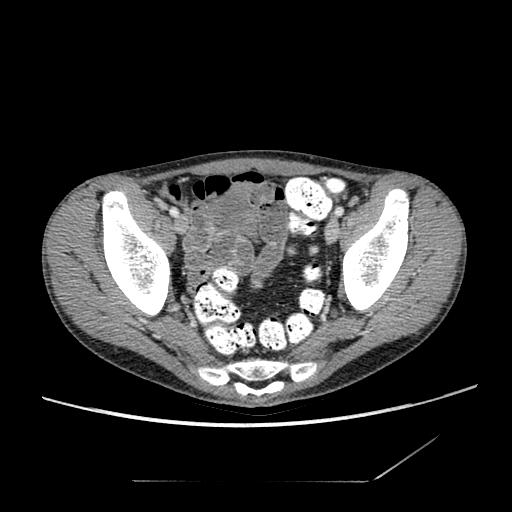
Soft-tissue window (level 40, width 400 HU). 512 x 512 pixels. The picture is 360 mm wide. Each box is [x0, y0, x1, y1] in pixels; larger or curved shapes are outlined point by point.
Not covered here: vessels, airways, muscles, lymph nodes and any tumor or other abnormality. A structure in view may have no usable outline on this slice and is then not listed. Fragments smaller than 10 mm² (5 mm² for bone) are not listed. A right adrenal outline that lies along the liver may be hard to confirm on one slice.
Transverse CT slice, boy aged 14, with intravenous and oral contrast.
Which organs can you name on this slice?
Small bowel, large bowel and bladder.
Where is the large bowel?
Outline 315,258 322,263 326,295 313,329 305,338 280,351 252,346 229,355 219,353 210,345 196,316 192,295 196,286 209,280 218,266 228,266 240,277 230,298 241,314 237,321 251,322 257,328 268,314 274,314 285,322 293,312 300,311 298,298 305,284 302,268; outline 296,175 315,180 325,175 331,175 348,183 343,200 319,223 316,234 311,239 297,238 288,229 290,209 285,196 286,182 290,177; [285, 243, 297, 257]; [308, 245, 319, 255].
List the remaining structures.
Small bowel: outline 246,171 260,172 283,187 288,214 281,257 259,288 253,285 248,273 241,275 228,263 217,264 205,279 191,286 186,278 182,246 189,221 177,205 158,193 159,186 183,176 231,175
Bladder: [215, 194, 249, 229]
Bone: outline 111,191 120,191 125,196 129,212 138,227 163,250 167,258 168,291 163,305 155,314 147,314 130,301 112,277 106,262 102,212 104,197; [199, 368, 228, 385]; [227, 360, 315, 381]; outline 273,382 282,382 283,386 277,391 271,393 266,392 259,395 254,393 247,393 244,395 237,391 235,386 235,384 241,383 254,390 260,390; outline 394,189 402,190 408,203 406,250 390,284 369,307 360,310 351,304 345,292 343,258 352,244 377,223 385,199
Body surface (skin): outline 230,150 305,152 411,172 439,187 461,217 467,253 461,286 437,328 403,358 356,383 311,399 259,410 217,405 171,391 122,371 79,342 54,309 42,273 42,238 59,202 75,187 101,174